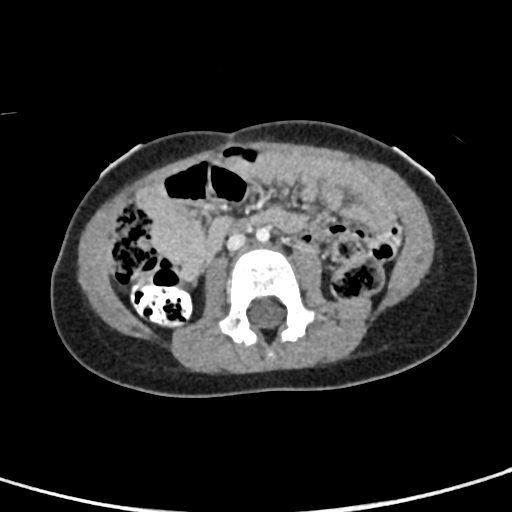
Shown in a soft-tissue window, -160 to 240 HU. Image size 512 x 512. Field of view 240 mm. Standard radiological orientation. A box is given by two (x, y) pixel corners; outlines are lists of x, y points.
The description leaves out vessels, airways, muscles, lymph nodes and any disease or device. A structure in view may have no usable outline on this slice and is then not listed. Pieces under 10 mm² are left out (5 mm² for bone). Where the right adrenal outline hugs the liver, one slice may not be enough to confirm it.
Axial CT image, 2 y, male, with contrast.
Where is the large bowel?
Outline (130, 197) (153, 218) (151, 242) (173, 264) (190, 294) (191, 319) (181, 327) (161, 327) (141, 318) (135, 312) (128, 292) (115, 282) (110, 272) (110, 234) (119, 209); outline (394, 222) (402, 226) (402, 238) (397, 253) (382, 266) (385, 273) (383, 287) (374, 295) (359, 301) (338, 301) (329, 288) (329, 278) (336, 264) (332, 259) (330, 241) (324, 228) (334, 223) (348, 223) (377, 234) (385, 231); area 23.9 cm².
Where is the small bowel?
Outline (231, 145) (249, 145) (360, 166) (388, 195) (397, 218) (385, 229) (372, 231) (328, 209) (317, 197) (303, 199) (298, 193) (298, 183) (292, 186) (261, 185) (246, 201) (238, 204) (217, 202) (200, 205) (196, 210) (205, 228) (217, 216) (243, 218) (274, 205) (320, 219) (325, 237) (317, 249) (304, 249) (271, 223) (256, 227) (248, 222) (243, 231) (234, 232) (224, 240) (193, 286) (189, 287) (175, 264) (156, 247) (152, 239) (156, 220) (140, 206) (134, 195) (142, 186); area 38.1 cm².
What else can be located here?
Bone: outline (258, 249) (277, 252) (284, 257) (293, 272) (302, 306) (313, 312) (313, 318) (306, 324) (303, 335) (294, 341) (282, 339) (281, 333) (288, 327) (287, 307) (274, 294) (257, 295) (250, 300) (245, 310) (248, 328) (256, 337) (253, 343) (238, 343) (220, 327) (220, 322) (230, 314) (230, 289) (235, 265) (241, 256)
Body surface (skin): outline (276, 120) (317, 120) (356, 130) (404, 152) (437, 181) (459, 213) (475, 257) (475, 297) (459, 332) (438, 353) (400, 373) (359, 385) (321, 391) (271, 390) (223, 397) (168, 397) (113, 383) (87, 369) (66, 348) (58, 334) (50, 303) (50, 284) (68, 225) (93, 183) (156, 138) (192, 130) (231, 133)